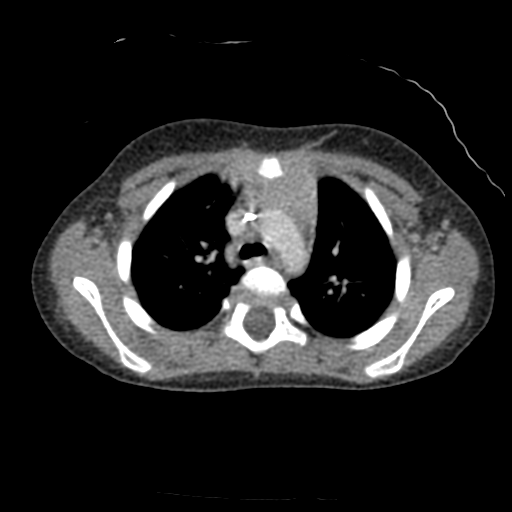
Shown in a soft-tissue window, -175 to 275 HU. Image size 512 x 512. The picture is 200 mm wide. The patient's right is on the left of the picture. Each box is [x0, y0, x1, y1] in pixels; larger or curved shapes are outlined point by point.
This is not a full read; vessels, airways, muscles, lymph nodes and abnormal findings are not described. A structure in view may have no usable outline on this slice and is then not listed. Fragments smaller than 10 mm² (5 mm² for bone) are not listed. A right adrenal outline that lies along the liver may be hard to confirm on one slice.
Transverse CT slice, girl, younger than 2 years, IV and oral contrast given.
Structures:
Spinal canal at [244, 308, 274, 336]. Right lung: outline 208,175 214,176 229,191 231,199 222,224 227,240 221,249 201,241 202,251 196,253 193,260 205,267 220,259 229,269 240,272 209,319 192,327 175,329 160,323 143,305 132,277 132,253 147,225 170,197; about 16.6 cm² on this slice. Left lung: outline 326,178 339,180 361,198 384,232 395,260 393,290 388,304 369,326 349,336 331,335 316,329 305,317 288,285 300,277 310,263 317,233 320,184; about 16.6 cm² on this slice. The thymus is at outline 260,180 290,180 305,184 312,188 316,195 315,217 311,219 301,209 290,202 273,201 254,194 244,193 245,186 248,183; about 2.4 cm² on this slice. The esophagus is at [246, 257, 265, 266]. Skeleton: outline 77,276 86,278 95,285 100,296 101,308 111,329 117,338 132,353 149,364 150,368 148,370 141,372 124,364 121,360 119,349 108,333 95,308 74,287 73,281 74,278; [117, 241, 131, 281]; [123, 297, 152, 332]; [144, 182, 174, 219]; outline 239,303 248,306 242,320 242,327 254,341 262,342 269,337 276,326 274,309 279,307 284,310 285,316 289,323 305,335 305,342 300,344 291,340 281,340 264,350 254,351 237,340 229,337 224,330 229,324 236,306; [243, 265, 284, 294]; [260, 158, 281, 177]; [290, 304, 303, 322]; outline 394,314 396,318 392,327 378,342 363,349 355,349 351,347 356,342 355,338 357,336 368,330 378,322; outline 366,189 369,189 373,192 383,207 391,226 390,235 386,231 372,209 365,195; outline 447,287 450,287 454,291 454,294 448,301 435,310 425,321 405,353 400,368 391,373 383,373 375,376 369,375 365,370 366,368 397,351 408,340 417,327 429,297 434,292; [396, 257, 410, 301]. Outer skin contour: outline 194,118 268,126 356,124 385,132 408,145 466,202 487,237 494,268 494,298 481,331 452,362 435,373 394,386 364,390 163,390 120,381 73,355 46,326 33,294 33,265 44,237 65,207 132,140 158,126.